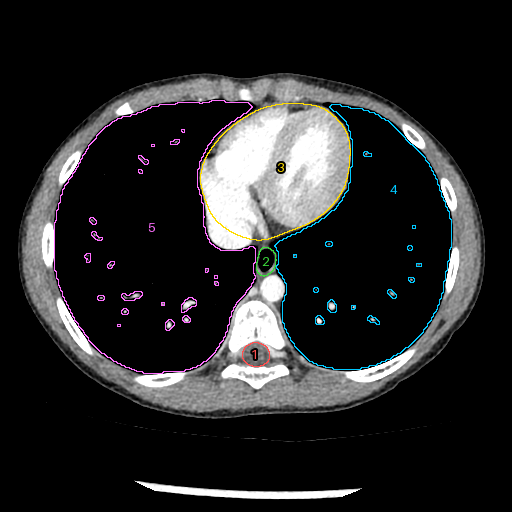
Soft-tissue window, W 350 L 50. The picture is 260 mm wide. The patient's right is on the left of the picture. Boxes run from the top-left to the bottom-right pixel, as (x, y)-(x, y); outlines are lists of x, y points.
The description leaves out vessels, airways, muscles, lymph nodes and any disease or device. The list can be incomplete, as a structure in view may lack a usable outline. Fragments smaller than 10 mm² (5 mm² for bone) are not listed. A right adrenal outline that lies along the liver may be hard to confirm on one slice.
Axial CT, 8 y, male, IV contrast given.
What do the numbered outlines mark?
1: spinal canal
2: esophagus
3: heart
4: left lung
5: right lung
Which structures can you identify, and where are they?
| Label | Position |
|---|---|
| Right lung | outline (211, 100) (248, 102) (252, 106) (223, 128) (207, 146) (199, 162) (197, 186) (209, 241) (221, 250) (253, 246) (255, 278) (233, 308) (223, 340) (206, 361) (184, 371) (143, 373) (101, 353) (74, 320) (54, 270) (56, 210) (62, 189) (88, 145) (112, 121) (159, 104) with a hole (135, 291) (142, 294) (133, 300) (125, 300) (121, 296) with a hole (189, 297) (196, 304) (182, 312) (181, 305) |
| Heart | outline (282, 103) (316, 105) (336, 117) (349, 140) (347, 178) (334, 203) (314, 220) (268, 239) (249, 239) (229, 231) (210, 213) (200, 184) (202, 164) (214, 143) (233, 124) (255, 110) |
| Spinal canal | outline (252, 342) (258, 342) (265, 345) (269, 351) (269, 359) (263, 365) (249, 365) (242, 358) (242, 351) (244, 347) |
| Esophagus | outline (262, 247) (268, 247) (273, 250) (276, 259) (273, 270) (264, 276) (260, 275) (256, 270) (257, 257) |
| Left lung | outline (331, 104) (362, 108) (388, 120) (429, 163) (451, 219) (451, 247) (443, 292) (431, 320) (400, 353) (360, 369) (333, 369) (317, 365) (294, 346) (282, 322) (286, 284) (276, 268) (278, 252) (274, 245) (323, 218) (336, 207) (348, 189) (352, 140) (346, 122) (329, 107) |
| Bones | outline (48, 224) (52, 227) (53, 230) (53, 257) (49, 264) (47, 264) (44, 261) (42, 256) (42, 234) (45, 226); outline (59, 301) (63, 303) (71, 318) (87, 341) (90, 349) (88, 352) (80, 347) (64, 324) (58, 311); (60, 153)-(79, 181); (118, 104)-(130, 113); outline (175, 372) (181, 373) (182, 377) (178, 381) (169, 385) (151, 387) (144, 385) (138, 381) (138, 378) (141, 376) (153, 374) (168, 374); outline (233, 364) (243, 367) (272, 367) (282, 365) (287, 369) (287, 372) (284, 375) (267, 381) (260, 387) (253, 387) (242, 379) (236, 377) (225, 377) (223, 375) (224, 370); outline (251, 301) (261, 302) (273, 313) (283, 340) (283, 344) (279, 348) (271, 348) (259, 340) (251, 341) (236, 351) (233, 351) (230, 348) (229, 341) (234, 326) (236, 312) (242, 305); (241, 90)-(248, 98); outline (408, 351) (411, 351) (412, 354) (402, 365) (391, 373) (378, 379) (372, 381) (356, 381) (348, 377) (347, 375) (350, 372) (364, 370) (388, 362); (403, 125)-(424, 147); (441, 179)-(456, 209); (446, 249)-(459, 289) |
| Skin surface | outline (276, 73) (315, 76) (371, 92) (405, 112) (445, 148) (471, 189) (483, 228) (484, 268) (475, 303) (464, 322) (430, 361) (387, 392) (353, 407) (320, 413) (204, 419) (165, 413) (135, 403) (81, 371) (56, 345) (33, 312) (24, 293) (18, 264) (20, 223) (30, 193) (47, 161) (64, 139) (99, 107) (126, 90) (188, 74) (250, 77) |